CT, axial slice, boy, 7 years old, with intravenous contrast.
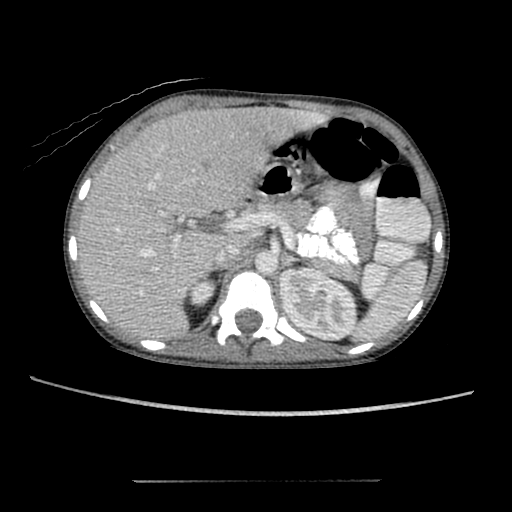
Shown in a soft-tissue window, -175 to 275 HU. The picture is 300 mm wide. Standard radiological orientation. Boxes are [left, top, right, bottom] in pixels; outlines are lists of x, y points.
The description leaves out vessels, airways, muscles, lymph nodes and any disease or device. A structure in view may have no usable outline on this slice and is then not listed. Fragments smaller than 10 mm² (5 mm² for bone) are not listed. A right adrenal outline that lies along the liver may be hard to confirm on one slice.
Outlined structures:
| Label | Position |
|---|---|
| Spinal canal | [235, 309, 261, 333] |
| Liver | outline 258,107 303,109 330,117 274,140 252,182 235,204 199,221 198,227 205,232 244,233 249,239 249,249 232,265 217,263 206,267 187,288 181,300 187,332 174,339 153,339 124,331 91,295 79,261 79,226 95,177 113,156 161,118 185,111 |
| Spleen | outline 412,263 422,263 426,269 426,276 421,292 410,310 394,327 374,339 359,341 352,338 354,330 388,281 401,268 |
| Stomach | [256, 160, 299, 199] |
| Pancreas | outline 298,199 307,201 311,207 311,211 307,220 300,228 297,228 288,220 273,211 261,210 258,208 258,203 260,201 281,202; outline 312,258 320,258 336,266 344,268 358,278 355,281 349,281 330,275 310,263 308,260 |
| Duodenum | [241, 194, 256, 207] |
| Small intestine | outline 332,183 353,186 362,200 373,202 373,244 370,256 364,263 354,265 325,257 303,257 296,250 295,235 310,218 314,193 |
| Large intestine | outline 337,115 368,122 393,140 405,162 417,174 422,200 431,217 429,237 425,243 419,244 417,256 399,266 370,301 361,298 360,286 365,264 374,259 377,236 375,198 363,198 357,183 338,181 310,163 268,155 275,143 315,128 |
| Right adrenal gland | [203, 266, 223, 282] |
| Right kidney | [189, 279, 216, 306] |
| Left kidney | outline 298,267 317,270 350,292 356,320 347,336 332,341 319,339 304,332 290,320 280,299 279,277 283,271 |
| Bones | [69, 236, 77, 259]; [79, 179, 90, 199]; [90, 300, 107, 321]; [141, 340, 164, 350]; outline 243,272 256,273 266,281 270,287 277,317 284,317 290,326 305,338 303,341 292,339 277,328 274,329 275,331 283,337 278,344 272,344 264,336 254,337 253,334 259,329 263,318 257,310 250,307 240,309 234,314 234,321 240,333 238,335 229,334 223,344 218,341 218,331 222,324 219,313 220,306 226,299 232,280; [349, 342, 372, 353]; [408, 300, 422, 319]; [434, 232, 442, 251] |
| Skin surface | outline 191,87 310,94 352,100 384,113 410,136 433,173 445,202 449,255 445,276 432,306 402,343 377,359 355,365 228,369 179,365 138,357 112,346 96,331 74,296 64,262 64,219 70,194 88,160 118,126 156,98 |